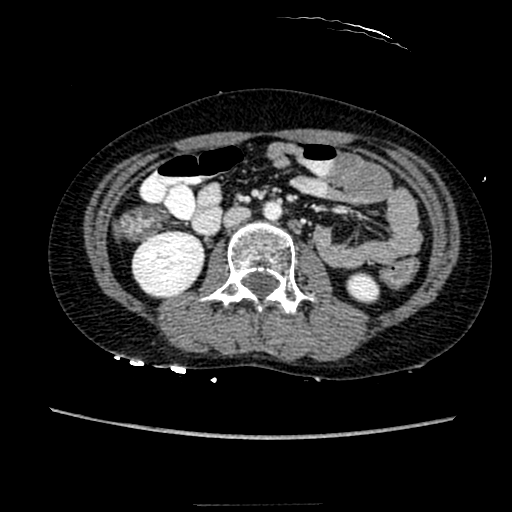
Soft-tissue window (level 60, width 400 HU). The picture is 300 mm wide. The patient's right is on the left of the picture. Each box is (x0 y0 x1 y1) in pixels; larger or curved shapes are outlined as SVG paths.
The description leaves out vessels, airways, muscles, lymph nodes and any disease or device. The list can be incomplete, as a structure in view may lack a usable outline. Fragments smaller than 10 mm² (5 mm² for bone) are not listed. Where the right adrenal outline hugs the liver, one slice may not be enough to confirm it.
Transverse CT slice, female aged 12, with intravenous and oral contrast.
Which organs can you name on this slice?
Large bowel, right kidney, small bowel and left kidney.
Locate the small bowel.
Outline M226 145L240 147L246 156L245 160L223 173L189 186L195 197L199 190L212 182L221 187L220 205L223 214L221 224L213 235L205 237L197 234L187 219L176 217L163 203H149L141 197V183L164 161Z; outline M274 141L328 144L353 152L386 169L394 178V185L406 189L415 201L419 217L417 227L423 235L419 250L386 264L368 261L350 268L327 264L314 245L316 224L324 227L344 248L352 250L392 235L385 205L336 201L299 191L291 185V179L301 174H314L289 154L285 155L289 164L283 168L276 167L266 151Z.
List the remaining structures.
- Large bowel: (112 205 168 242); (379 257 419 289)
- Right kidney: outline M164 232H183L195 237L202 247L204 259L199 274L186 289L169 297H156L147 293L137 282L132 271V261L141 243Z
- Left kidney: (346 273 379 302)
- Bone: outline M257 223L278 228L291 239L294 257L293 278L304 296L292 311L285 310L278 301L269 298L279 285V280L270 273L250 271L241 278V284L252 293L253 298L245 297L224 303L210 297L226 283L230 275L228 248L232 237L241 228Z
- Body surface (skin): outline M246 88L308 92L366 108L422 136L461 173L477 197L489 230L491 279L481 310L454 345L422 365H407L386 375L352 381H324L256 366L196 368L190 371L174 365L151 367L105 351L68 318L50 280L48 240L56 209L74 177L99 150L131 128L199 98Z